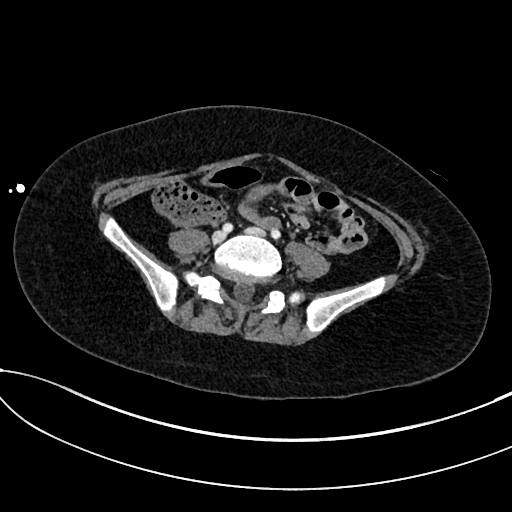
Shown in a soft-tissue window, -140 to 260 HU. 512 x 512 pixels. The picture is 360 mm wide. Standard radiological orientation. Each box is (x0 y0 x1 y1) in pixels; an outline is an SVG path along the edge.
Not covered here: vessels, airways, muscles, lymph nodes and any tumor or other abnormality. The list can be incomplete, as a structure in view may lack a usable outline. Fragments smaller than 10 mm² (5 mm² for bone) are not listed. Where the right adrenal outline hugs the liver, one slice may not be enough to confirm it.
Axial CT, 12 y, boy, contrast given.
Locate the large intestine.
Outline M171 180H182L196 190L216 199L226 210V219L211 225L191 228L177 227L169 219L158 213L153 208L151 202V194L154 188Z; (201 165 263 189).
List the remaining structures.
- Small intestine: outline M288 175L304 178L316 190L335 193L360 214L365 220L369 239L367 245L343 255L322 253L310 246L305 241L308 235L326 233L337 238L341 234L339 224L324 212L313 209L307 215L310 227H298L282 206L294 199L281 193H269L257 207L260 218L278 217L281 221L280 228L265 229L240 213L238 205L251 188L259 184L279 183Z
- Bones: outline M111 219L137 250L174 276L177 284L175 289V300L170 308L163 309L159 305L150 282L139 265L120 246L105 234L104 230L106 224Z; outline M191 273L199 277L211 276L214 278L219 283L218 291L221 301L217 302L203 297L198 291V286L196 284H190L188 282L187 276Z; (215 236 281 276); (263 292 283 313); (292 295 298 300); outline M379 278L383 280V287L380 292L345 307L321 329L317 331L310 329L308 326V307L313 301L319 298L347 292Z
- Skin surface: outline M221 105L301 112L348 126L405 161L455 205L483 248L491 280L485 327L465 360L439 377L409 387L384 389L343 399L264 401L194 391L110 365L68 344L40 318L20 285L13 245L24 197L42 173L64 152L98 134L179 110Z